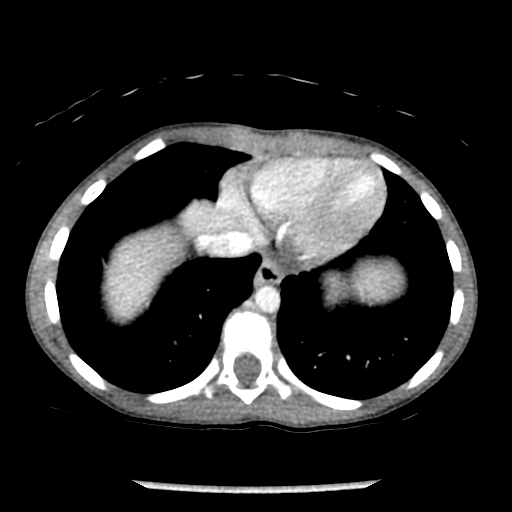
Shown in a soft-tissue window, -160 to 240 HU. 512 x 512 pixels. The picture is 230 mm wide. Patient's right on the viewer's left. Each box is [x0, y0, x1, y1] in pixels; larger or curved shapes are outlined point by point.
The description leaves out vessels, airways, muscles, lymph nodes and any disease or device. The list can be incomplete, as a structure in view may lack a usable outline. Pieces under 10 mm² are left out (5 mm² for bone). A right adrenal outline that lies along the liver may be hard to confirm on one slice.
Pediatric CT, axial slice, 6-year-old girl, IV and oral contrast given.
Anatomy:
| Organ or tissue | Where |
|---|---|
| Vertebral canal | outline 243,355 252,356 258,362 260,367 260,371 257,378 250,382 243,382 239,380 234,372 236,361 |
| Right lung | outline 182,142 240,152 246,158 230,165 221,174 214,197 194,195 172,212 123,231 112,239 99,255 95,288 97,321 110,331 129,330 149,313 165,284 177,271 202,258 230,260 254,255 251,292 227,312 209,360 192,379 162,391 133,391 102,376 79,355 68,339 56,289 60,261 80,217 109,184 141,160; area 49.8 cm² |
| Left lung | outline 387,171 400,178 418,196 437,226 451,269 449,316 433,352 410,377 370,397 343,397 310,386 288,364 278,341 282,282 288,276 307,273 317,293 318,310 327,318 341,311 385,310 410,294 413,287 411,271 390,249 358,251 343,263 337,262 368,236 382,217 388,200 388,184 384,175; area 38.8 cm² |
| Heart | outline 282,157 354,157 369,161 379,170 386,192 380,216 358,241 328,260 309,267 292,263 258,233 230,190 232,179 250,163 263,158; area 25.8 cm² |
| Esophagus | outline 266,260 272,261 282,269 284,275 283,279 279,283 268,283 255,286 253,281 260,264; area 1.2 cm² |
| Liver | outline 170,221 187,260 162,282 139,319 125,323 115,322 107,313 102,282 112,250 123,238 153,224; outline 377,255 394,256 406,270 407,288 396,303 377,307 345,305 331,310 322,306 319,282 322,272 350,265 359,256; area 18.7 cm² |
| Bone | [44, 282, 58, 322]; [49, 227, 68, 258]; [71, 355, 103, 387]; [81, 180, 104, 203]; [136, 139, 164, 158]; outline 214,359 217,361 218,370 200,388 197,393 191,393 180,399 164,403 157,403 151,399 151,397 155,394 173,390 191,382 197,378; outline 238,312 255,314 263,318 269,325 271,370 279,382 290,390 290,393 284,398 279,393 280,389 269,383 247,404 227,384 220,382 219,377 224,369 223,355 226,350 224,329 227,321 with a hole 243,350 250,351 261,362 261,371 256,380 258,386 254,389 242,390 236,387 237,379 233,372 233,361 238,353; outline 281,358 284,360 293,375 309,389 331,396 356,401 359,404 358,406 353,409 342,410 335,409 320,402 304,388 280,373 278,369 278,363; [372, 154, 399, 173]; [409, 352, 441, 387]; [421, 193, 441, 218]; [446, 241, 461, 270]; [451, 290, 464, 323] |
| Body surface (skin) | outline 188,123 342,132 375,141 415,168 449,208 465,240 475,273 477,303 473,327 463,350 447,371 408,403 377,417 324,429 292,429 253,423 217,427 178,425 134,417 101,402 59,368 38,343 25,305 28,269 45,227 69,194 122,148 154,130 |